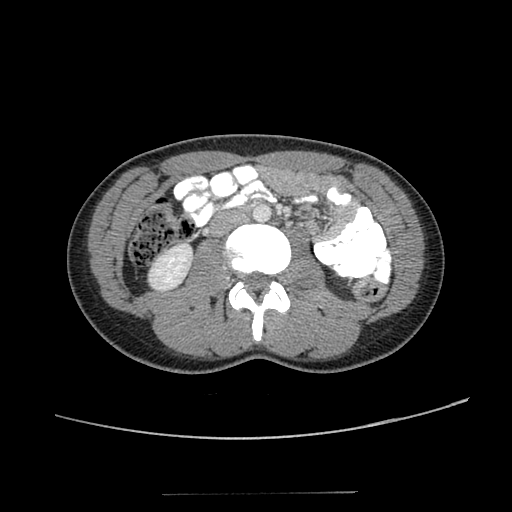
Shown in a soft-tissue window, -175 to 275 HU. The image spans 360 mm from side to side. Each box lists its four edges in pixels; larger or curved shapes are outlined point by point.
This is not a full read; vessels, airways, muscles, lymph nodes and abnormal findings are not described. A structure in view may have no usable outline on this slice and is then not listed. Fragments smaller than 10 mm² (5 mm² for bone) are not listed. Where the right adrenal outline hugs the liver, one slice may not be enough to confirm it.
Axial CT image, 16-year-old girl, IV and oral contrast given.
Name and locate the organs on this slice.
Large intestine: outline (170, 187) (173, 197) (179, 201) (179, 209) (195, 224) (197, 230) (191, 239) (172, 244) (150, 263) (135, 265) (130, 260) (127, 247) (136, 231) (139, 219) (148, 206); left=353, top=278, right=388, bottom=302
Right kidney: left=147, top=243, right=193, bottom=290
Small intestine: outline (241, 164) (328, 172) (346, 178) (352, 192) (383, 229) (391, 256) (389, 282) (374, 275) (341, 276) (316, 257) (305, 226) (312, 219) (323, 229) (333, 223) (334, 211) (324, 200) (320, 203) (291, 203) (281, 197) (276, 204) (267, 201) (247, 203) (222, 210) (200, 228) (183, 209) (181, 199) (174, 193) (175, 184) (196, 174) (210, 178)
Skeleton: outline (244, 224) (272, 226) (287, 238) (291, 257) (284, 269) (275, 274) (269, 274) (257, 270) (248, 273) (232, 267) (232, 260) (239, 253) (227, 247) (226, 241) (233, 231); outline (238, 282) (243, 284) (246, 292) (258, 306) (262, 304) (264, 295) (269, 291) (270, 284) (272, 282) (276, 282) (283, 287) (290, 301) (289, 307) (283, 313) (271, 308) (268, 308) (263, 312) (262, 334) (259, 340) (254, 339) (252, 332) (254, 312) (246, 307) (235, 309) (229, 302) (230, 290)
Outer skin contour: outline (220, 134) (275, 134) (352, 148) (393, 168) (419, 193) (433, 214) (441, 235) (443, 276) (429, 315) (405, 344) (371, 363) (332, 373) (301, 371) (265, 359) (252, 359) (208, 373) (177, 373) (128, 357) (96, 331) (74, 297) (66, 264) (70, 231) (82, 205) (115, 168) (130, 158) (174, 142)